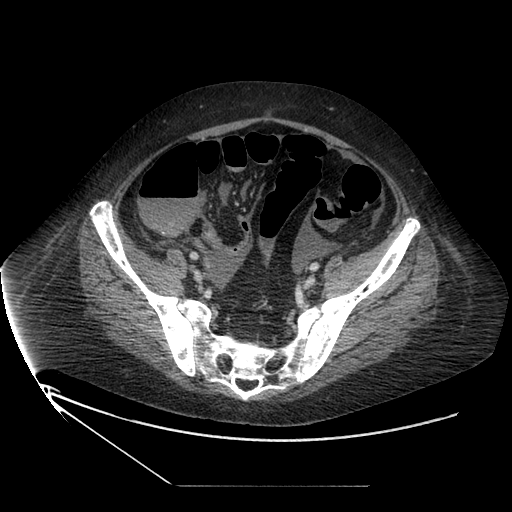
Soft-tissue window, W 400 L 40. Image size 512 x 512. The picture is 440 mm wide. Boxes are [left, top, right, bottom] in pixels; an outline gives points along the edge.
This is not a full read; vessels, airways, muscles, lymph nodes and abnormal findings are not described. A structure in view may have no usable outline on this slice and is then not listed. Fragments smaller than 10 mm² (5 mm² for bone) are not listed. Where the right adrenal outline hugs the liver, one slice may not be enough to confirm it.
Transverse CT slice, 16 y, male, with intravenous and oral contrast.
Anatomy:
[{"structure": "small intestine", "location": ["outline 249,131 269,132 278,136 280,151 271,164 259,165 251,160 245,170 232,172 222,162 212,175 202,175 198,158 200,141 219,138 229,133 242,135", "outline 250,209 253,210 250,219 252,242 248,253 243,258 232,259 226,257 215,251 203,239 202,224 203,218 205,218 212,223 216,233 225,244 233,245 238,243 242,238 242,231 236,220 236,216 241,215"]},
{"structure": "large intestine", "location": ["outline 184,140 194,140 197,143 198,185 204,199 199,213 189,226 179,235 168,237 154,233 141,222 137,212 136,195 142,173 161,153", "outline 294,133 313,134 327,144 329,152 324,164 324,178 287,218 275,237 269,262 264,268 256,240 256,217 262,197 273,187 272,177 286,156 281,137", "outline 353,161 369,165 380,176 383,182 381,200 376,206 361,213 338,232 326,233 313,221 314,200 316,197 323,197 333,204 339,196 340,175 345,167"]},
{"structure": "skeleton", "location": ["outline 99,202 107,202 111,206 125,257 146,287 158,295 204,304 211,313 208,328 213,334 272,350 273,355 262,366 271,374 282,370 287,360 284,349 297,336 299,319 308,309 319,308 330,296 346,294 360,285 375,269 409,218 415,219 419,228 391,276 355,305 327,359 313,375 283,389 271,387 243,399 226,385 210,380 200,370 195,376 190,376 177,365 156,312 144,293 112,258 98,234 90,211 with a hole 225,353 233,360 233,367 226,376 219,369 with a hole 238,378 257,379 259,383 252,390 244,391 235,383"]},
{"structure": "outer skin contour", "location": ["outline 240,80 291,82 332,90 373,112 403,139 457,220 492,260 507,289 499,333 493,349 483,361 448,379 390,401 284,431 178,417 113,395 85,381 58,373 37,375 30,369 16,342 2,301 1,263 50,215 112,144 145,114 189,90"]}]